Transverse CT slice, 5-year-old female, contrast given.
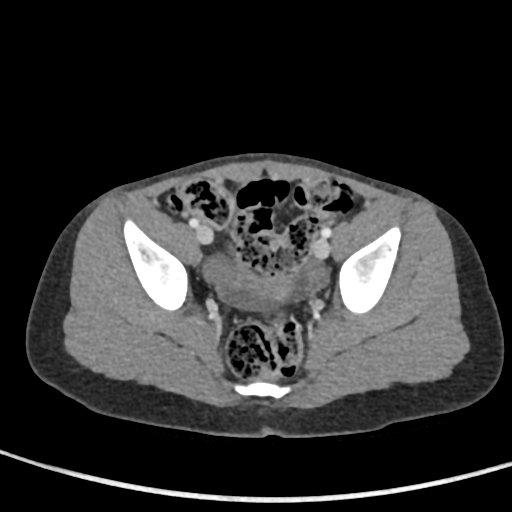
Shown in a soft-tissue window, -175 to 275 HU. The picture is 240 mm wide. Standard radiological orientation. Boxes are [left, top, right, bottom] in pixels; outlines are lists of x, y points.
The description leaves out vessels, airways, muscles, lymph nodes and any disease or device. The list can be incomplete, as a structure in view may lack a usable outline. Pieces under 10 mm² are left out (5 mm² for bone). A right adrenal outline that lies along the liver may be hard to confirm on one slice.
Outlined structures:
- Large intestine: outline 202,178 217,183 231,195 234,214 256,206 272,207 275,229 279,234 303,213 292,199 292,191 298,184 309,186 326,178 343,180 353,187 356,204 348,216 321,229 309,258 293,276 287,296 277,298 247,287 241,279 229,223 219,231 195,216 175,215 165,208 164,200 173,187
- Gonads (ovaries): [203, 251, 236, 284]; [305, 260, 330, 290]
- Rectum: outline 286,315 293,316 299,321 303,336 302,361 297,375 288,381 243,381 234,376 226,364 223,353 224,342 231,329 243,320 271,323
- Small intestine: [236, 176, 291, 207]
- Bones: outline 128,220 183,266 187,276 187,289 183,302 176,309 168,310 157,304 139,280 124,236 124,226; [235, 382, 289, 397]; outline 393,227 399,230 400,238 384,290 376,303 367,311 353,312 345,305 340,292 339,274 341,267 350,256
- Skin surface: outline 244,153 279,153 319,160 411,190 456,219 479,255 504,336 503,364 490,390 462,409 374,431 327,437 243,438 167,429 108,417 83,407 44,382 28,359 26,326 46,260 70,220 91,201 123,184 204,160